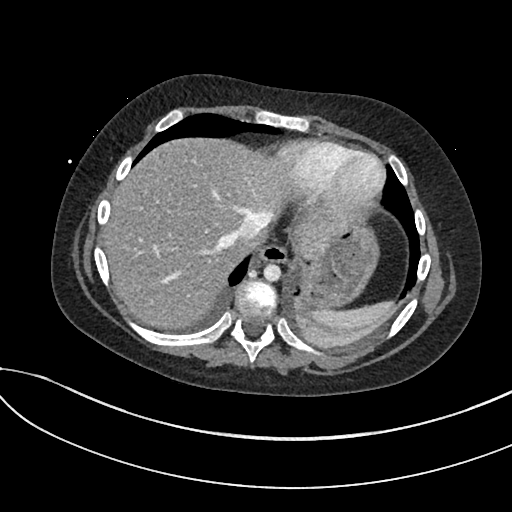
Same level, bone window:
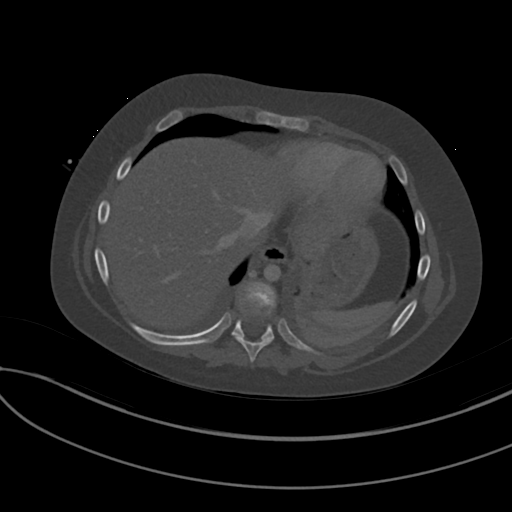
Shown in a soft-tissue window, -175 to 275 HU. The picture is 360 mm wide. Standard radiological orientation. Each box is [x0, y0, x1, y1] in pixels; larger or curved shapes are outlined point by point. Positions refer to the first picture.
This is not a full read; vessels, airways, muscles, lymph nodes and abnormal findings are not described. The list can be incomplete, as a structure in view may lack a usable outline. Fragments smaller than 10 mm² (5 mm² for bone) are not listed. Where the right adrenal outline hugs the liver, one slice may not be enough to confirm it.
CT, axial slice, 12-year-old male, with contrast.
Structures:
Vertebral canal: [243, 316, 264, 336]. Right lung: outline 196,114 217,114 247,124 263,125 276,130 276,132 240,131 233,135 223,137 175,137 156,145 145,154 142,153 148,143 159,132 163,132 185,118; outline 245,260 247,267 244,275 239,281 234,284 231,284 229,281 230,275. The left lung is at outline 388,168 393,171 405,189 413,210 413,221 419,237 420,253 417,262 415,283 404,295 401,294 404,289 408,270 408,240 398,220 382,204 383,191 386,183 386,171. Heart: outline 291,139 317,140 373,155 385,169 380,195 370,201 325,204 298,201 285,185 275,162 277,151. Esophagus at [259, 245, 287, 262]. Liver: outline 184,138 230,140 268,155 283,185 302,205 378,202 379,207 365,223 342,226 326,233 310,259 305,259 298,252 291,237 292,221 297,211 295,205 288,204 279,217 269,210 246,211 242,215 239,235 249,239 267,228 267,237 227,272 221,292 205,316 192,325 179,328 150,325 136,317 118,294 110,272 104,235 112,199 120,183 156,147. The spleen is at outline 385,301 393,301 393,303 384,314 374,321 358,327 338,328 327,326 315,321 309,313 313,310 348,310. Stomach at outline 351,226 365,226 375,234 379,254 369,279 356,297 341,305 326,307 310,302 305,296 305,281 322,240 331,232. The bone is at outline 96,248 101,250 106,258 108,268 108,278 106,284 102,279 98,271 98,267 96,265 94,257 94,251; [97, 200, 110, 223]; [116, 157, 131, 179]; outline 226,313 229,314 231,319 229,324 212,342 208,341 198,344 171,346 157,344 143,337 131,325 131,323 135,324 141,328 159,334 193,334 211,327; outline 174,111 180,112 181,117 164,129 157,130 156,126 158,123; outline 238,320 241,321 240,325 243,332 243,338 249,342 260,341 268,325 271,327 273,334 272,340 258,351 252,361 250,360 250,357 246,349 232,335 232,332; [245, 282, 275, 307]; outline 260,112 269,112 272,114 276,114 278,116 290,118 300,118 307,122 307,126 305,129 302,130 287,127 284,125 274,125 259,122 257,117; outline 281,319 285,321 289,330 299,340 316,352 315,353 305,349 299,349 289,343 278,330 278,323; outline 391,156 396,158 404,168 407,177 407,182 405,184 399,179 394,172 394,168 389,162; outline 413,300 416,301 416,305 413,312 405,323 393,335 390,335 393,323 404,308; [415, 210, 425, 234]; [418, 254, 430, 279]. The body surface (skin) is at outline 190,74 214,74 275,88 372,98 401,110 431,135 465,190 481,248 481,279 475,307 462,332 436,361 396,385 372,391 314,397 211,391 172,381 142,367 101,345 70,322 56,300 50,266 58,212 74,167 103,127 126,104 157,84.